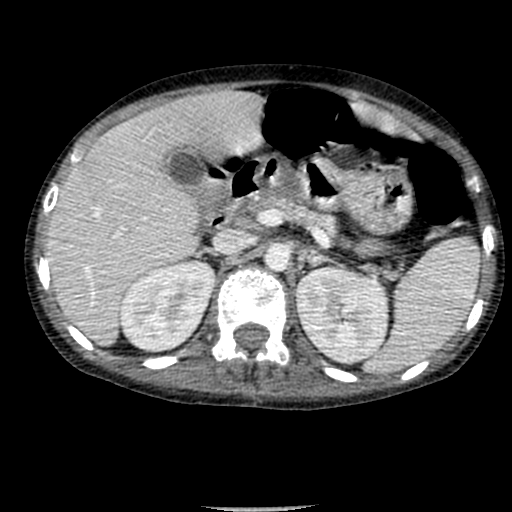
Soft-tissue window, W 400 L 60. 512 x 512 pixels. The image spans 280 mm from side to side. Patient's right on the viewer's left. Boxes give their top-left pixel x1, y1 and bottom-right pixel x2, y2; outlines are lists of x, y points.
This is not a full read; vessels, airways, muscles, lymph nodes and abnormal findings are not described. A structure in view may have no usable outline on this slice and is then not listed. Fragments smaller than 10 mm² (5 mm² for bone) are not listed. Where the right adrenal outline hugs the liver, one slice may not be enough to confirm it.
Transverse CT slice, boy aged 12, IV and oral contrast given.
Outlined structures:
- Spinal canal: outline [245, 324, 256, 324, 263, 327, 267, 331, 267, 339, 262, 345, 256, 348, 249, 349, 242, 346, 236, 341, 234, 332, 240, 326]
- Liver: outline [214, 91, 244, 91, 262, 97, 259, 129, 263, 140, 251, 151, 224, 156, 217, 162, 186, 148, 173, 149, 165, 154, 163, 173, 195, 200, 198, 243, 188, 257, 147, 269, 127, 284, 118, 301, 117, 339, 101, 347, 66, 318, 56, 299, 49, 238, 64, 186, 86, 151, 116, 124, 158, 106]; outline [353, 100, 367, 102, 387, 111, 412, 129, 421, 137, 423, 142, 420, 143, 402, 135, 390, 135, 366, 125, 357, 117, 351, 109, 349, 103]; 85.3 cm²
- Gallbladder: outline [175, 151, 190, 152, 200, 159, 205, 169, 205, 175, 201, 181, 191, 185, 180, 184, 173, 181, 167, 175, 166, 160, 169, 155]; 3.3 cm²
- Spleen: outline [454, 237, 468, 237, 479, 249, 476, 291, 460, 327, 427, 357, 398, 371, 386, 374, 364, 371, 362, 364, 376, 354, 390, 336, 393, 298, 402, 279, 430, 248]; 26.1 cm²
- Stomach: outline [312, 156, 320, 156, 343, 170, 365, 166, 400, 169, 411, 187, 408, 222, 391, 234, 372, 234, 346, 211, 326, 211, 268, 192, 254, 193, 237, 200, 231, 198, 232, 178, 247, 161, 281, 157, 299, 162]; 25.7 cm²
- Pancreas: outline [254, 196, 280, 196, 312, 210, 326, 213, 332, 218, 333, 226, 330, 230, 326, 229, 278, 207, 261, 207, 244, 214, 239, 220, 233, 219, 232, 214, 236, 207, 243, 201]; outline [369, 239, 384, 240, 389, 245, 388, 251, 385, 254, 374, 258, 366, 258, 362, 256, 356, 250, 356, 248, 359, 243]; 5.6 cm²
- Duodenum: x1=211 y1=213 x2=225 y2=229
- Large intestine: outline [242, 156, 244, 160, 239, 163, 229, 173, 227, 177, 225, 195, 213, 207, 209, 214, 205, 216, 200, 205, 198, 193, 206, 180, 208, 167, 211, 165, 216, 166, 222, 162, 239, 158]; outline [292, 86, 313, 87, 339, 95, 356, 123, 388, 139, 417, 144, 433, 142, 446, 150, 463, 174, 472, 209, 472, 223, 456, 230, 422, 223, 408, 171, 378, 153, 335, 146, 293, 159, 281, 152, 268, 150, 262, 130, 265, 98, 273, 90]; 36.6 cm²
- Right kidney: outline [185, 261, 205, 262, 213, 271, 211, 291, 201, 319, 193, 332, 174, 347, 162, 351, 138, 347, 126, 337, 121, 325, 120, 306, 126, 289, 147, 272]; 19.1 cm²
- Left kidney: outline [326, 266, 363, 274, 379, 283, 385, 291, 388, 322, 383, 341, 369, 355, 351, 364, 337, 362, 319, 350, 308, 337, 298, 315, 296, 294, 302, 279]; 21.1 cm²
- Bones: x1=37 y1=258 x2=50 y2=288; x1=44 y1=185 x2=58 y2=211; x1=68 y1=326 x2=92 y2=350; x1=144 y1=356 x2=176 y2=369; outline [246, 269, 252, 273, 258, 271, 270, 275, 282, 287, 285, 321, 281, 331, 281, 342, 288, 351, 288, 360, 284, 364, 256, 358, 260, 352, 264, 355, 267, 353, 265, 343, 270, 331, 264, 325, 251, 321, 241, 323, 232, 332, 236, 344, 234, 350, 237, 353, 240, 351, 245, 359, 236, 356, 218, 360, 212, 352, 220, 339, 217, 321, 220, 289, 229, 276]; x1=325 y1=367 x2=356 y2=382; x1=402 y1=361 x2=427 y2=380; x1=466 y1=300 x2=483 y2=329; x1=483 y1=226 x2=493 y2=254
- Skin surface: outline [262, 63, 327, 66, 388, 82, 437, 111, 476, 155, 499, 214, 505, 249, 505, 276, 500, 301, 487, 332, 467, 361, 451, 375, 392, 397, 328, 409, 280, 410, 186, 404, 144, 395, 84, 373, 70, 364, 44, 333, 26, 288, 24, 244, 36, 196, 67, 143, 109, 105, 149, 82, 191, 70]